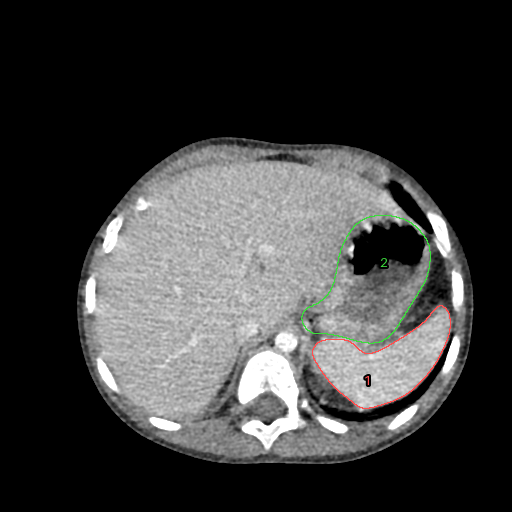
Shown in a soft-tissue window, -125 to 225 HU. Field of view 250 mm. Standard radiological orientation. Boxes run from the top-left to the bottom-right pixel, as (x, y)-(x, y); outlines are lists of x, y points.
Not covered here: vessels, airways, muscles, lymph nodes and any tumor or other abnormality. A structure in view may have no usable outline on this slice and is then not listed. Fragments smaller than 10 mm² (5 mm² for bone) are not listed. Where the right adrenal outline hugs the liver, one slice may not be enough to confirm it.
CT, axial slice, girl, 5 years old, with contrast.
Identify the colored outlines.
1: spleen
2: stomach
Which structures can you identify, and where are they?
| Structure | Location |
|---|---|
| Spinal canal | (253, 395)-(279, 421) |
| Left lung | outline (402, 198) (405, 199) (415, 209) (424, 220) (424, 224) (422, 224) (417, 219) (414, 218) (400, 204) (399, 199) |
| Liver | outline (258, 161) (307, 165) (351, 178) (383, 193) (402, 214) (372, 213) (355, 221) (341, 240) (333, 271) (323, 290) (307, 296) (294, 311) (237, 346) (227, 361) (217, 393) (204, 409) (180, 417) (152, 412) (125, 392) (100, 348) (96, 306) (104, 268) (128, 226) (165, 189) (207, 169) |
| Spleen | outline (439, 305) (446, 308) (450, 318) (445, 345) (427, 375) (411, 391) (393, 401) (369, 408) (357, 406) (328, 381) (313, 358) (313, 347) (325, 339) (348, 340) (365, 353) (377, 351) (417, 327) |
| Stomach | outline (374, 215) (403, 218) (424, 235) (429, 245) (430, 261) (423, 285) (395, 330) (382, 341) (368, 343) (310, 332) (302, 323) (303, 311) (330, 290) (340, 249) (350, 230) (360, 220) |
| Right adrenal gland | (225, 351)-(237, 379) |
| Left adrenal gland | (310, 359)-(321, 379) |
| Bones | (86, 278)-(95, 312); (98, 358)-(117, 390); (103, 218)-(121, 252); (137, 199)-(148, 209); (150, 417)-(179, 430); outline (267, 350) (279, 354) (289, 364) (298, 389) (297, 415) (302, 422) (299, 422) (293, 429) (281, 432) (267, 448) (260, 439) (245, 432) (242, 427) (252, 420) (258, 420) (268, 426) (279, 418) (286, 418) (289, 413) (288, 406) (271, 389) (264, 390) (245, 403) (242, 403) (238, 396) (240, 380) (248, 362) (256, 354); (318, 417)-(347, 433); (389, 405)-(417, 429); (428, 213)-(449, 244); (443, 337)-(459, 372); (452, 271)-(463, 306) |
| Skin surface | outline (213, 137) (291, 144) (339, 143) (366, 148) (408, 171) (445, 212) (459, 236) (469, 267) (473, 293) (471, 336) (465, 363) (453, 388) (434, 414) (414, 432) (380, 451) (339, 463) (220, 463) (185, 455) (147, 439) (124, 423) (105, 402) (86, 366) (78, 333) (77, 290) (88, 246) (117, 201) (145, 171) (177, 148) |